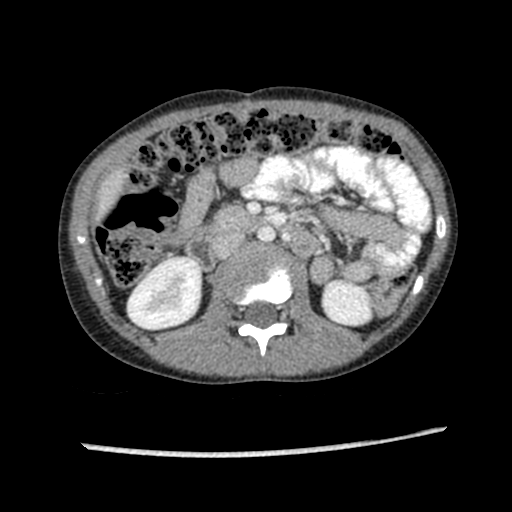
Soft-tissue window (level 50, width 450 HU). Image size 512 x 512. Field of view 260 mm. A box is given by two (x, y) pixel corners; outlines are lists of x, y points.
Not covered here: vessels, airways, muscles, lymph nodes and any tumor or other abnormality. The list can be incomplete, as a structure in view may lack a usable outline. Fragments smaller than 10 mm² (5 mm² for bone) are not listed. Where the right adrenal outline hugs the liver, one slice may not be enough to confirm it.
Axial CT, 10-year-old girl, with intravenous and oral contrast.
Structures:
| Organ or tissue | Where |
|---|---|
| Liver | outline (121, 168) (124, 170) (124, 174) (115, 200) (101, 219) (97, 221) (95, 218) (94, 208) (98, 188) (102, 181) (110, 173) |
| Large intestine | outline (242, 107) (284, 108) (362, 122) (393, 136) (401, 146) (403, 156) (379, 155) (350, 143) (321, 141) (298, 152) (207, 159) (187, 173) (163, 170) (159, 173) (159, 180) (180, 204) (172, 240) (134, 284) (118, 288) (96, 251) (94, 232) (122, 192) (134, 151) (167, 128); outline (411, 264) (414, 264) (416, 266) (416, 271) (408, 290) (397, 308) (391, 314) (385, 317) (381, 317) (376, 312) (373, 304) (372, 290) (374, 285) (390, 276) (400, 273) |
| Right kidney | outline (176, 256) (190, 258) (200, 267) (201, 295) (196, 311) (185, 321) (163, 329) (149, 330) (137, 326) (126, 311) (129, 295) (155, 266) |
| Small intestine | outline (323, 145) (353, 146) (367, 154) (401, 159) (413, 166) (429, 198) (432, 222) (429, 229) (420, 235) (421, 245) (416, 255) (401, 270) (375, 278) (368, 284) (341, 275) (320, 284) (312, 281) (310, 266) (317, 256) (354, 261) (361, 256) (366, 243) (363, 237) (350, 238) (330, 228) (320, 215) (325, 206) (348, 210) (362, 207) (358, 193) (342, 183) (315, 195) (275, 202) (244, 197) (236, 187) (217, 178) (213, 197) (200, 224) (181, 245) (173, 244) (187, 192) (186, 181) (203, 166) (215, 166) (234, 158) (252, 158) (259, 162) (269, 156) (301, 154) |
| Duodenum | (186, 224)-(219, 270); (290, 227)-(321, 258) |
| Pancreas | (213, 205)-(255, 229) |
| Spinal canal | (247, 302)-(276, 327) |
| Left kidney | (321, 279)-(372, 326) |
| Bones | outline (276, 323) (284, 324) (285, 330) (283, 333) (273, 335) (269, 338) (265, 347) (265, 352) (263, 354) (260, 352) (260, 348) (257, 341) (252, 336) (241, 335) (238, 331) (239, 328) (244, 324) (250, 324) (257, 328) (265, 329); outline (279, 270) (284, 270) (288, 277) (291, 293) (287, 299) (280, 303) (273, 303) (263, 299) (254, 299) (248, 303) (242, 303) (247, 293) (252, 287) (267, 282) (273, 276) (274, 273); (413, 276)-(422, 293); (437, 217)-(445, 237) |
| Skin surface | outline (276, 86) (326, 90) (385, 108) (412, 125) (436, 153) (447, 173) (455, 199) (457, 241) (451, 266) (430, 310) (417, 328) (387, 354) (355, 371) (319, 381) (198, 384) (150, 373) (112, 356) (97, 345) (79, 323) (62, 280) (58, 227) (64, 194) (74, 172) (104, 139) (168, 100) (210, 89) (250, 91) |